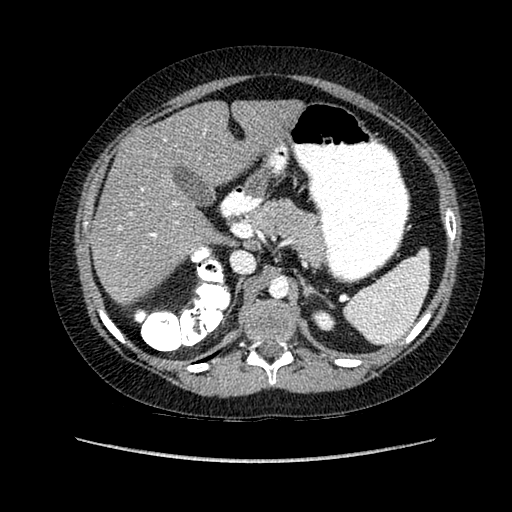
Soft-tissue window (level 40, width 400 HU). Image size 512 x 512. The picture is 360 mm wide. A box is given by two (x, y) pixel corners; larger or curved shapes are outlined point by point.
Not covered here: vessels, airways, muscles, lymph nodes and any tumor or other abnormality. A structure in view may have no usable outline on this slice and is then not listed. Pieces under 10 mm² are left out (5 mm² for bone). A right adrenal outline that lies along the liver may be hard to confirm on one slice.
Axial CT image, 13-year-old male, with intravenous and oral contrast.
Anatomy:
Spinal canal: (258, 338)-(282, 357). The liver is at outline (286, 99) (301, 101) (297, 112) (283, 132) (264, 147) (248, 167) (232, 178) (214, 184) (184, 163) (172, 163) (169, 167) (172, 180) (207, 223) (229, 242) (203, 242) (146, 295) (127, 302) (114, 299) (105, 289) (96, 269) (90, 232) (104, 185) (123, 142) (180, 110) (207, 101) (226, 103) (229, 126) (240, 136) (243, 126) (233, 112) (235, 101); about 103.1 cm² on this slice. The gallbladder is at outline (177, 164) (186, 166) (213, 187) (216, 193) (216, 199) (213, 203) (210, 205) (200, 206) (185, 192) (176, 182) (171, 172) (171, 168); about 5.3 cm² on this slice. Spleen: outline (423, 248) (426, 248) (429, 254) (429, 284) (414, 321) (395, 341) (386, 344) (371, 342) (344, 318) (344, 308) (359, 291); about 24.2 cm² on this slice. Stomach at outline (314, 102) (345, 107) (388, 146) (397, 156) (401, 176) (411, 198) (409, 217) (398, 250) (377, 271) (352, 282) (340, 282) (331, 275) (319, 210) (309, 194) (309, 180) (291, 149) (284, 173) (270, 179) (267, 197) (252, 195) (242, 186) (261, 166) (267, 150) (286, 136) (304, 106); about 77.9 cm² on this slice. Pancreas: outline (284, 197) (290, 198) (299, 209) (318, 217) (326, 258) (325, 265) (320, 269) (313, 269) (301, 259) (299, 243) (293, 235) (283, 237) (273, 234) (267, 237) (259, 227) (254, 231) (249, 219) (241, 219) (230, 225) (226, 223) (227, 219) (247, 214) (267, 201); (243, 238)-(260, 251); about 15.6 cm² on this slice. Duodenum: outline (237, 186) (240, 186) (248, 196) (260, 199) (262, 201) (256, 207) (249, 211) (234, 216) (223, 217) (220, 214) (219, 210) (220, 204) (224, 197); about 4.0 cm² on this slice. The large intestine is at outline (201, 247) (210, 248) (215, 259) (222, 265) (225, 285) (231, 293) (231, 306) (225, 312) (223, 320) (197, 344) (167, 352) (156, 351) (140, 338) (139, 328) (131, 319) (131, 311) (137, 307) (147, 307) (179, 312) (187, 304) (199, 282) (191, 255); about 24.8 cm² on this slice. The right adrenal gland is at (233, 282)-(242, 307). The left adrenal gland is at outline (300, 275) (311, 286) (329, 299) (334, 305) (333, 307) (329, 307) (316, 295) (311, 295) (307, 300) (304, 296) (303, 287) (300, 282); about 1.7 cm² on this slice. The left kidney is at (313, 310)-(334, 331); about 1.7 cm² on this slice. The skeleton is at outline (100, 311) (102, 311) (116, 327) (121, 334) (123, 341) (118, 339) (107, 328) (100, 316); (188, 363)-(208, 372); outline (252, 351) (270, 366) (287, 351) (291, 354) (292, 360) (289, 363) (280, 366) (277, 369) (275, 373) (275, 382) (270, 383) (268, 380) (269, 378) (267, 372) (261, 366) (252, 365) (248, 363) (247, 359); (280, 342)-(285, 346); (335, 358)-(360, 367); outline (426, 314) (429, 314) (429, 318) (425, 325) (413, 339) (410, 341) (406, 341) (406, 338) (415, 325); (445, 210)-(455, 238). Outer skin contour at outline (250, 44) (327, 50) (354, 58) (382, 72) (422, 107) (457, 151) (473, 181) (485, 239) (483, 278) (475, 307) (465, 330) (445, 360) (414, 388) (385, 403) (322, 419) (220, 421) (185, 417) (130, 399) (110, 386) (79, 353) (58, 314) (48, 265) (50, 231) (60, 188) (80, 150) (119, 102) (155, 72) (202, 52).